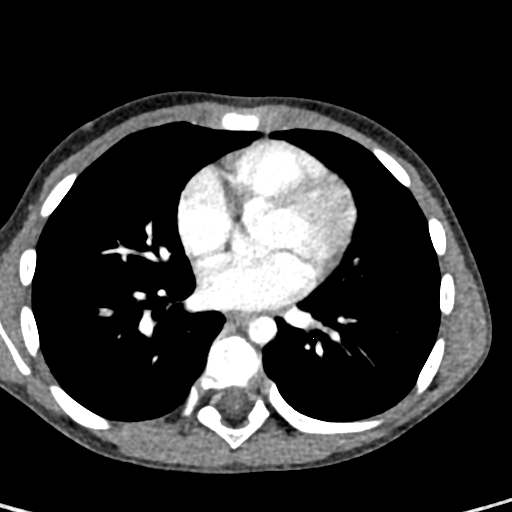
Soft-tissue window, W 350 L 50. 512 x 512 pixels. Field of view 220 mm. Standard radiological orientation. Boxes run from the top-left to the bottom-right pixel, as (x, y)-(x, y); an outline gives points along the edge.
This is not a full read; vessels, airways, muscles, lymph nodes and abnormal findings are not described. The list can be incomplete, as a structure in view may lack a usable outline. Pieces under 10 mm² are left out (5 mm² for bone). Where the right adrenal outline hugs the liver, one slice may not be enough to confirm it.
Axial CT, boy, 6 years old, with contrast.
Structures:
Right lung: outline (176, 122) (254, 135) (248, 143) (202, 165) (181, 188) (175, 208) (175, 227) (183, 255) (189, 263) (193, 288) (186, 297) (175, 300) (163, 287) (155, 291) (155, 295) (165, 301) (162, 317) (177, 305) (186, 314) (216, 312) (223, 317) (223, 322) (207, 348) (203, 367) (180, 403) (156, 417) (113, 419) (77, 401) (56, 378) (44, 356) (32, 306) (38, 243) (50, 217) (87, 168) (127, 136) with a hole (151, 217) (154, 219) (153, 249) (158, 243) (166, 245) (172, 253) (169, 264) (154, 264) (137, 256) (130, 256) (125, 264) (116, 254) (99, 254) (107, 247) (114, 247) (116, 238) (128, 247) (145, 248) (143, 225) with a hole (135, 289) (146, 291) (152, 301) (135, 305) (130, 295) with a hole (155, 301) (159, 303) (153, 316) (162, 320) (154, 329) (154, 337) (148, 340) (135, 328) (141, 308) (152, 307) with a hole (90, 303) (121, 311) (111, 318) (91, 318) (97, 311) (89, 306). Heart: outline (265, 140) (282, 141) (299, 148) (342, 182) (353, 205) (351, 230) (338, 260) (324, 278) (303, 296) (271, 309) (227, 307) (210, 298) (198, 282) (180, 234) (180, 200) (190, 180) (205, 167). Spinal canal: (219, 389)-(251, 418). The esophagus is at (229, 311)-(253, 322). Left lung at outline (288, 130) (337, 134) (372, 154) (413, 197) (425, 219) (435, 253) (439, 271) (439, 322) (433, 344) (409, 390) (390, 407) (366, 417) (329, 421) (307, 415) (282, 396) (278, 385) (264, 368) (265, 349) (278, 341) (278, 320) (289, 328) (303, 331) (303, 348) (308, 352) (311, 350) (322, 361) (324, 343) (319, 337) (311, 343) (308, 335) (312, 332) (326, 336) (350, 358) (353, 354) (342, 342) (339, 329) (358, 324) (359, 319) (339, 313) (332, 324) (326, 324) (301, 304) (330, 279) (338, 276) (337, 281) (344, 282) (349, 272) (372, 263) (360, 255) (350, 259) (346, 256) (350, 250) (358, 249) (356, 227) (360, 214) (352, 188) (319, 157) (277, 135) with a hole (354, 342) (359, 344) (374, 361) (375, 369) (358, 351). The bones are at outline (1, 325) (2, 329) (17, 351) (20, 358) (29, 369) (29, 373) (24, 374) (17, 366) (7, 344) (1, 335); (19, 250)-(35, 284); (20, 307)-(38, 354); outline (72, 174) (74, 174) (75, 177) (70, 187) (60, 201) (51, 212) (47, 215) (42, 215) (42, 206) (53, 189) (63, 179); outline (52, 386) (58, 387) (78, 404) (103, 419) (106, 422) (107, 427) (92, 428) (77, 422) (57, 402) (51, 391); (185, 388)-(197, 413); outline (258, 400) (263, 403) (264, 407) (268, 412) (268, 415) (254, 431) (234, 448) (217, 432) (204, 424) (198, 418) (198, 414) (201, 409) (207, 406) (211, 406) (219, 414) (219, 422) (223, 426) (229, 429) (238, 430) (244, 428) (250, 422) (248, 416); (202, 336)-(259, 388); (222, 113)-(258, 129); outline (272, 384) (274, 384) (279, 395) (290, 407) (298, 413) (309, 418) (331, 423) (361, 423) (372, 421) (376, 421) (378, 423) (367, 429) (351, 432) (316, 433) (302, 431) (291, 424) (271, 402) (269, 391); (374, 149)-(409, 185); outline (440, 339) (443, 341) (443, 353) (439, 365) (427, 386) (422, 391) (419, 391) (419, 375) (434, 346); (429, 219)-(445, 254); (440, 274)-(454, 313). Skin surface at outline (173, 91) (287, 96) (334, 104) (380, 124) (419, 156) (435, 177) (459, 222) (489, 305) (491, 339) (487, 354) (474, 375) (456, 394) (395, 439) (358, 457) (302, 471) (222, 477) (153, 471) (112, 461) (67, 437) (1, 391) (1, 221) (13, 210) (44, 159) (68, 135) (118, 106).